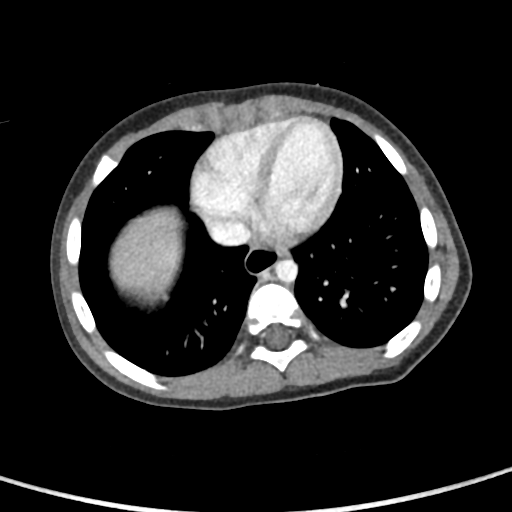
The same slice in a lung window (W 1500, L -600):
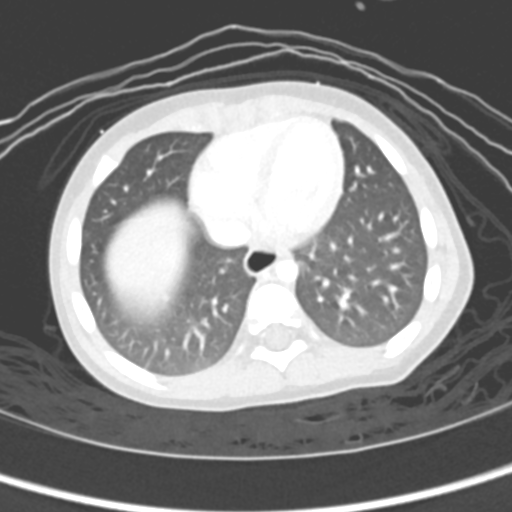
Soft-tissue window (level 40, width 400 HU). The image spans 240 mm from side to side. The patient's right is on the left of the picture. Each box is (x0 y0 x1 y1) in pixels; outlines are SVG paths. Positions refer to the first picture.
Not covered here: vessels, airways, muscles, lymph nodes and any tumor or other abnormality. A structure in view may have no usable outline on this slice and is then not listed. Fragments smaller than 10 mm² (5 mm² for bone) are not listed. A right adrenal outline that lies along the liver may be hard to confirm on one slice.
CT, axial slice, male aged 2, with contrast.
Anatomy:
| Label | Position |
|---|---|
| Right lung | outline M168 131L210 132L213 136L191 170L185 207L171 202L157 203L126 220L115 234L106 257L107 275L115 294L126 308L142 315L151 316L165 308L184 269L192 221L218 246H245L243 266L255 278L243 319L229 349L215 363L183 375L154 373L116 351L96 325L79 276L82 223L93 192L131 146L148 136Z; area 48.4 cm² |
| Liver | outline M167 207L175 208L181 217V258L162 298L153 303L141 302L127 295L114 281L110 267L112 247L134 218Z; area 11.7 cm² |
| Heart | outline M297 116L325 123L339 147L341 186L331 212L313 233L292 246L264 241L238 245L217 242L190 206L191 178L196 163L219 136Z; area 34.7 cm² |
| Esophagus | (245 247 279 274); area 1.6 cm² |
| Vertebral canal | (264 324 289 349) |
| Left lung | outline M334 120L348 122L363 133L401 177L417 209L427 252L423 291L417 310L406 325L375 345H346L333 339L309 317L296 296V280L303 263L296 259L294 251L316 240L343 192L344 155L332 127Z with a hole M344 287L352 291L349 308L341 310L336 297Z; area 40.2 cm² |
| Bone | (66 219 80 263); outline M74 293H78L83 298L91 313L94 322V327L91 331H88L81 324L76 314L72 302V294Z; (94 156 116 183); outline M106 352H113L151 374L155 382L162 386L163 388L158 389L145 385L122 373L110 363L106 357Z; (248 284 300 334); outline M297 340L302 341L306 347L295 355L287 363L283 370H280L276 366L265 360L254 358L251 355L256 348L260 346L271 352H281L289 348Z; outline M377 135L385 140L396 151L405 166V172H400L389 160L376 140L375 137Z; outline M413 322H417L420 325L419 330L414 338L398 354L392 357H387L385 354L388 351L387 345L389 341Z; (421 208 437 246); (424 266 440 300) |
| Body surface (skin) | outline M270 82H303L340 90L374 108L405 135L437 179L463 237L471 264L467 298L441 340L406 375L390 383L235 409H182L127 397L103 383L84 366L70 346L58 317L50 277V244L66 187L86 153L113 126L137 110L178 94Z |